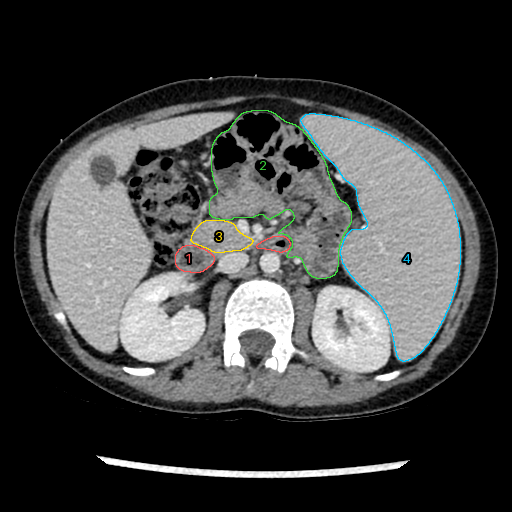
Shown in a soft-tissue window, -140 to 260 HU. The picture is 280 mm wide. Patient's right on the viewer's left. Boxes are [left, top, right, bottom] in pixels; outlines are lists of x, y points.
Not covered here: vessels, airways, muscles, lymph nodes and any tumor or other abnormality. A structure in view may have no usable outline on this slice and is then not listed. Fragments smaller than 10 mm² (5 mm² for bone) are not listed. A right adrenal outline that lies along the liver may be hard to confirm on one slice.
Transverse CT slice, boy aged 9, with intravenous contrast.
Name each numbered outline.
1: duodenum
2: small intestine
3: pancreas
4: spleen
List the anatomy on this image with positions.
Liver: outline 210,112 233,115 176,146 140,147 122,177 125,194 152,254 146,271 126,296 119,311 116,346 112,352 104,353 78,332 54,288 47,254 47,226 54,188 79,153 114,132 with a hole 96,152 111,154 119,167 118,178 105,190 96,188 87,173 87,161
Gallbladder: [89, 154, 117, 187]
Right kidney: outline 168,271 186,272 198,285 191,291 165,299 161,304 165,313 172,316 186,308 197,309 205,317 205,328 199,341 183,354 164,361 142,361 130,355 120,342 120,314 126,300 138,285
Large intestine: outline 143,148 170,155 183,177 197,187 202,200 197,222 187,239 176,248 172,262 166,267 154,262 152,241 124,184 134,168 137,154
Duodenum: [175, 245, 214, 272]; [256, 236, 290, 252]
Pancreas: [190, 220, 253, 252]
Small intestine: outline 251,110 271,111 303,130 324,159 337,195 351,211 351,222 339,245 337,271 330,277 313,277 299,257 286,256 292,241 278,232 294,217 289,209 270,219 262,214 232,219 219,219 209,214 209,200 217,192 211,171 212,144 241,113
Spinal canal: [239, 329, 273, 354]
Spleen: outline 309,113 355,120 397,138 430,165 449,194 460,237 457,283 434,336 411,359 398,359 386,315 342,263 340,249 346,234 351,229 364,228 367,222 358,205 355,188 342,177 302,125 300,119
Left kidney: outline 331,284 358,290 379,308 385,318 391,345 389,357 379,369 362,373 342,368 324,357 314,344 311,324 317,295 320,289
Bones: [56, 312, 63, 321]; [124, 367, 153, 375]; outline 252,280 266,280 279,285 286,291 291,301 293,310 291,344 295,351 280,372 265,365 272,357 271,351 276,341 268,331 259,327 245,329 237,337 240,345 239,353 244,359 244,364 228,366 224,362 226,306 238,287; [376, 372, 398, 380]
Skin surface: outline 240,75 324,80 378,96 401,108 430,130 473,182 491,219 497,246 493,307 483,336 472,354 453,374 427,393 383,413 317,421 283,419 249,411 203,414 163,411 125,401 94,385 62,361 32,325 16,276 14,232 22,196 43,159 81,124 131,96 180,80